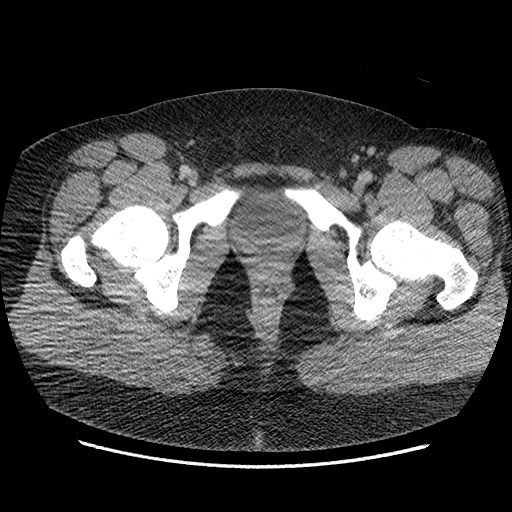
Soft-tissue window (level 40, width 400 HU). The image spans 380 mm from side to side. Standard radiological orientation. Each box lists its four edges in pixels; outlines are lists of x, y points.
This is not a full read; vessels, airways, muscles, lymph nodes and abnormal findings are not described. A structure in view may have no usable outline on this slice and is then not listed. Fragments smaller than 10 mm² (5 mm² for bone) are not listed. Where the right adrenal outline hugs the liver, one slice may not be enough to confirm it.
CT, axial slice, female aged 14, with intravenous and oral contrast.
On this slice:
Upper right femur: left=61, top=235, right=96, bottom=287; outline (134, 205) (143, 205) (152, 209) (165, 225) (168, 236) (162, 255) (152, 263) (138, 268) (124, 265) (92, 241) (92, 235) (103, 223) (120, 211)
Bladder: outline (258, 196) (286, 198) (300, 209) (303, 215) (304, 234) (301, 241) (290, 251) (248, 254) (236, 247) (229, 229) (231, 213) (241, 202)
Rectum: left=256, top=288, right=278, bottom=326
Upper left femur: outline (397, 221) (460, 251) (477, 274) (473, 291) (467, 299) (454, 307) (445, 308) (436, 299) (444, 287) (444, 280) (439, 275) (431, 273) (420, 279) (409, 279) (390, 274) (375, 263) (371, 254) (375, 236) (385, 226)
Remaining bones: outline (225, 189) (236, 195) (228, 212) (219, 224) (212, 226) (206, 221) (200, 221) (194, 226) (189, 239) (190, 254) (180, 274) (183, 279) (178, 282) (177, 305) (170, 310) (171, 314) (158, 313) (159, 309) (157, 307) (153, 309) (155, 306) (146, 296) (146, 289) (134, 276) (135, 271) (152, 264) (166, 254) (173, 255) (177, 252) (179, 231) (178, 224) (173, 218) (174, 215) (186, 211); outline (310, 189) (316, 191) (330, 203) (354, 228) (359, 229) (360, 233) (354, 246) (357, 262) (361, 266) (369, 261) (380, 272) (391, 275) (396, 283) (385, 308) (370, 322) (360, 319) (354, 312) (352, 300) (355, 294) (347, 266) (350, 252) (350, 236) (347, 229) (336, 222) (326, 230) (319, 229) (309, 217) (306, 209) (297, 200) (286, 194) (286, 190)
Body surface (skin): outline (238, 88) (287, 88) (341, 98) (387, 112) (420, 128) (443, 128) (473, 136) (486, 147) (510, 218) (510, 294) (487, 364) (464, 403) (452, 416) (407, 435) (334, 451) (282, 455) (203, 453) (142, 443) (95, 429) (57, 412) (41, 394) (16, 344) (1, 293) (1, 218) (21, 156) (38, 140) (76, 124) (131, 112) (165, 100)